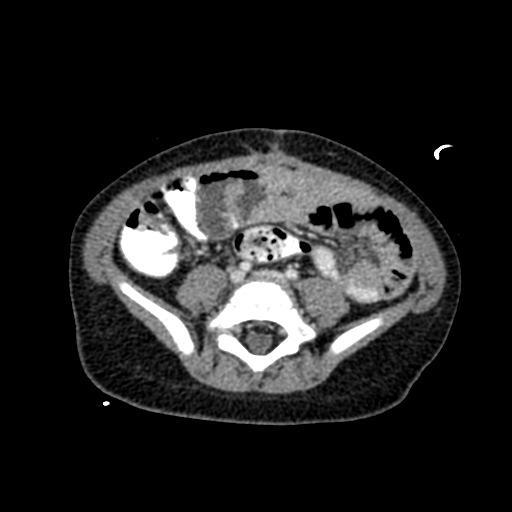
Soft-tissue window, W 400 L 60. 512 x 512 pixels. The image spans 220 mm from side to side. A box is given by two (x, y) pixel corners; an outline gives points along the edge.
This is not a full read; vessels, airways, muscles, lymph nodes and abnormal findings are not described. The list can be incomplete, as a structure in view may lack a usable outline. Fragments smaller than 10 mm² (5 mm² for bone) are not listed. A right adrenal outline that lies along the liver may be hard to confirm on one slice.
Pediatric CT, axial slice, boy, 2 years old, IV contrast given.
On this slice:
Small intestine at outline (258, 162) (281, 163) (329, 176) (364, 188) (390, 203) (417, 251) (415, 275) (406, 291) (396, 298) (379, 302) (353, 301) (333, 281) (322, 277) (311, 259) (315, 244) (336, 250) (340, 242) (292, 221) (257, 222) (237, 229) (221, 241) (194, 241) (151, 194) (181, 175); 35.3 cm². Large intestine at outline (146, 197) (151, 197) (159, 204) (182, 241) (175, 270) (161, 279) (146, 277) (130, 269) (120, 256) (116, 244) (118, 229) (124, 216) (133, 205); (232, 223)-(313, 264); 11.8 cm². Bones at outline (122, 283) (128, 284) (141, 295) (174, 315) (187, 330) (193, 344) (192, 351) (186, 354) (179, 349) (178, 345) (174, 341) (172, 335) (164, 324) (155, 315) (122, 291) (120, 287); outline (255, 281) (278, 285) (286, 293) (301, 320) (315, 334) (310, 339) (302, 341) (295, 352) (282, 355) (260, 371) (254, 371) (241, 358) (221, 349) (218, 337) (224, 333) (228, 334) (249, 353) (267, 355) (288, 336) (279, 323) (268, 319) (247, 319) (223, 329) (210, 326) (230, 302) (234, 293) (243, 285); outline (376, 318) (379, 318) (381, 322) (373, 330) (337, 353) (335, 353) (332, 350) (332, 344) (341, 335) (356, 326). The skin surface is at outline (252, 127) (306, 131) (360, 152) (396, 176) (425, 203) (455, 248) (460, 268) (460, 292) (448, 335) (406, 396) (382, 413) (352, 421) (295, 425) (241, 424) (179, 417) (141, 409) (107, 395) (90, 380) (80, 363) (70, 302) (68, 264) (72, 232) (83, 209) (113, 180) (167, 148) (206, 134).